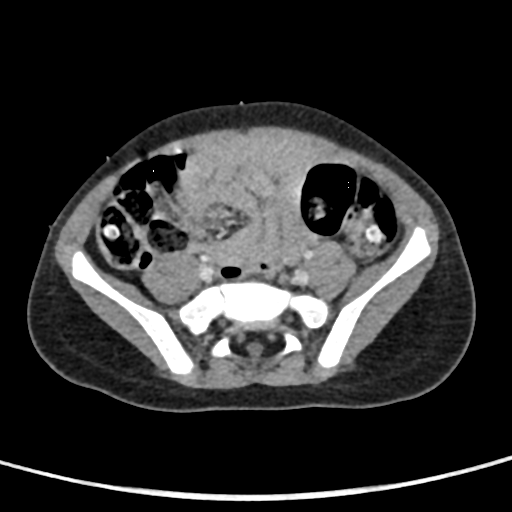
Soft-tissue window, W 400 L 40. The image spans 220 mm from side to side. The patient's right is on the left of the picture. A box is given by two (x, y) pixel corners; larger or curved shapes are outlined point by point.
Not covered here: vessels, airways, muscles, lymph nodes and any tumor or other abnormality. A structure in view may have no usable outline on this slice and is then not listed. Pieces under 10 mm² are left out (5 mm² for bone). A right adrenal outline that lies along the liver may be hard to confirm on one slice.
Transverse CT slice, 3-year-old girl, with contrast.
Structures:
[{"structure": "large intestine", "location": ["outline (180, 150) (187, 152) (188, 163) (179, 174) (169, 212) (189, 231) (188, 248) (179, 253) (157, 256) (146, 270) (112, 267) (98, 247) (96, 225) (114, 183) (124, 170) (139, 160) (159, 152)", "outline (273, 252) (279, 253) (284, 262) (284, 266) (271, 278) (267, 278) (259, 273) (252, 272) (241, 279) (226, 280) (222, 278) (218, 272) (222, 266) (229, 264) (236, 264) (244, 268) (249, 268)", "outline (324, 161) (344, 162) (370, 176) (387, 191) (395, 205) (399, 222) (397, 238) (385, 252) (367, 263) (359, 261) (348, 251) (343, 233) (331, 238) (320, 237) (311, 232) (300, 217) (298, 195) (303, 176) (311, 165)"]},
{"structure": "small intestine", "location": ["outline (248, 133) (299, 138) (334, 150) (347, 159) (315, 161) (304, 170) (297, 190) (297, 211) (302, 225) (319, 241) (306, 249) (294, 264) (287, 264) (277, 250) (249, 266) (214, 263) (206, 253) (190, 250) (192, 233) (173, 210) (175, 192) (181, 174) (188, 169) (192, 152) (210, 142)"]},
{"structure": "bones", "location": ["outline (77, 252) (82, 253) (94, 271) (114, 290) (135, 304) (156, 312) (163, 317) (192, 363) (189, 372) (184, 374) (174, 372) (144, 327) (125, 307) (73, 275) (72, 259)", "outline (242, 283) (265, 284) (286, 291) (292, 297) (309, 296) (320, 300) (327, 308) (325, 320) (317, 327) (310, 327) (300, 312) (288, 304) (270, 320) (243, 322) (228, 317) (222, 311) (209, 321) (203, 331) (195, 333) (180, 317) (180, 310) (204, 290) (223, 284)", "(213, 338)-(229, 356)", "(284, 334)-(301, 353)", "outline (417, 227) (424, 231) (430, 252) (416, 264) (380, 288) (366, 302) (355, 321) (338, 362) (329, 367) (323, 366) (318, 359) (342, 309) (365, 293) (394, 265)"]},
{"structure": "skin surface", "location": ["outline (261, 100) (306, 104) (346, 120) (401, 158) (440, 197) (455, 225) (475, 295) (473, 332) (453, 371) (439, 385) (418, 397) (369, 409) (326, 406) (195, 413) (168, 413) (136, 407) (73, 383) (57, 373) (33, 343) (27, 310) (46, 237) (65, 204) (108, 157) (155, 122) (202, 106)"]}]